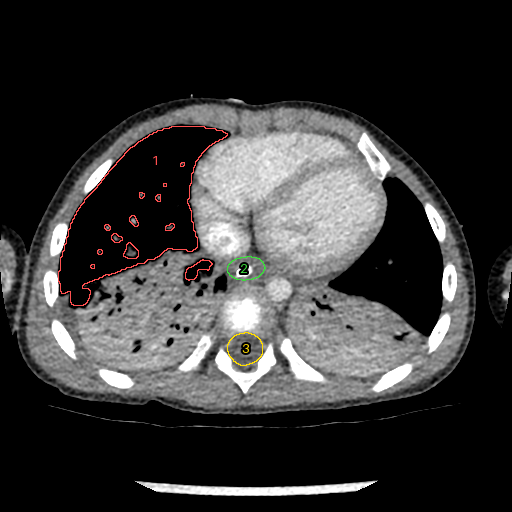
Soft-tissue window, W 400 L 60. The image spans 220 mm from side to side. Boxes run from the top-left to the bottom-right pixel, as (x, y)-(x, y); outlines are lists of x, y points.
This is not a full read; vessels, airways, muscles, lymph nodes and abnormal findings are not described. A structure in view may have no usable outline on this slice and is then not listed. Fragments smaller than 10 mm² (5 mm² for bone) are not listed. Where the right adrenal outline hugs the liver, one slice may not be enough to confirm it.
CT, axial slice, boy aged 6, IV contrast given.
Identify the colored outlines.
1: right lung
2: esophagus
3: spinal canal
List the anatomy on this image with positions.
Spinal canal: (227, 332)-(262, 365)
Right lung: outline (171, 126) (204, 126) (227, 133) (201, 154) (191, 174) (187, 202) (197, 247) (192, 251) (168, 248) (154, 259) (85, 283) (82, 287) (90, 290) (87, 302) (71, 304) (70, 292) (60, 291) (58, 271) (76, 211) (130, 147) (149, 134) with a hole (129, 242) (138, 251) (135, 258) (123, 255); (185, 259)-(212, 280)
Left lung: outline (387, 178) (396, 178) (415, 197) (439, 247) (441, 304) (435, 324) (427, 333) (377, 299) (332, 286) (334, 280) (361, 258) (384, 227) (388, 210) (384, 186)
Heart: outline (263, 131) (304, 131) (336, 138) (354, 149) (376, 177) (384, 198) (381, 224) (368, 246) (348, 266) (321, 277) (294, 277) (261, 255) (218, 249) (198, 231) (192, 184) (199, 163) (217, 144)
Esophagus: (227, 256)-(265, 280)
Bones: (44, 272)-(57, 304); (50, 224)-(66, 254); (52, 321)-(74, 356); (85, 161)-(110, 190); (100, 370)-(131, 387); (181, 336)-(210, 370); outline (268, 348) (271, 348) (273, 352) (275, 359) (274, 363) (245, 391) (226, 373) (221, 370) (216, 362) (216, 357) (218, 353) (222, 351) (229, 357) (232, 367) (236, 371) (250, 373) (257, 368) (259, 360); (226, 298)-(259, 330); outline (285, 340) (288, 340) (291, 343) (294, 351) (310, 367) (321, 375) (321, 380) (315, 381) (301, 379) (296, 376) (292, 370) (289, 360) (281, 349) (281, 345); outline (363, 135) (368, 137) (387, 162) (388, 169) (384, 174) (381, 174) (378, 171) (372, 169) (365, 156) (360, 150) (358, 143); (374, 364)-(411, 391); (426, 206)-(445, 239); (428, 315)-(449, 349); (442, 265)-(456, 299)
Skin surface: outline (187, 98) (226, 98) (251, 103) (302, 100) (342, 108) (364, 118) (396, 142) (431, 179) (457, 219) (478, 267) (489, 267) (501, 254) (510, 250) (510, 301) (501, 307) (486, 309) (477, 317) (457, 364) (436, 385) (393, 401) (345, 409) (239, 417) (201, 415) (150, 402) (123, 405) (87, 401) (49, 385) (29, 367) (1, 307) (4, 303) (0, 281) (1, 230) (19, 234) (31, 231) (76, 161) (115, 126) (153, 106)